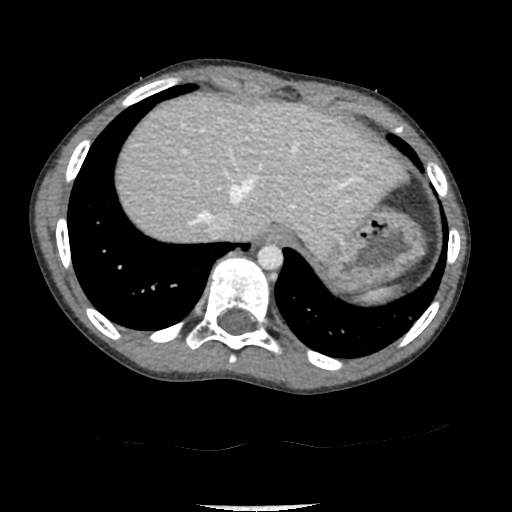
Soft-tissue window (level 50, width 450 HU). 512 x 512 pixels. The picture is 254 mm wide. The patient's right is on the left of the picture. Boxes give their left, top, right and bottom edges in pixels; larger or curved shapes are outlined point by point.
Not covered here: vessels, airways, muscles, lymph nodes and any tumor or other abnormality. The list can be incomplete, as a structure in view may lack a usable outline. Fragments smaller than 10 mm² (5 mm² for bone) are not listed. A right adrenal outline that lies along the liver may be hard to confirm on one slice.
Axial CT, 8-year-old girl, with intravenous contrast.
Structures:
Right lung: outline (186, 85) (193, 88) (157, 101) (129, 130) (115, 156) (111, 176) (113, 191) (127, 221) (154, 242) (177, 246) (221, 242) (234, 245) (213, 260) (201, 294) (178, 321) (160, 329) (127, 327) (107, 317) (88, 298) (78, 280) (68, 233) (70, 197) (92, 145) (117, 116) (159, 92). Liver at outline (189, 94) (212, 95) (245, 104) (300, 102) (353, 127) (402, 164) (410, 181) (387, 192) (322, 261) (290, 225) (280, 222) (271, 222) (258, 237) (248, 240) (168, 242) (156, 239) (137, 227) (124, 210) (116, 189) (116, 164) (131, 133) (154, 108) (167, 100). Spinal canal at left=219, top=307, right=253, bottom=334. Esophagus at left=265, top=224, right=293, bottom=241. The left lung is at outline (287, 248) (305, 261) (334, 300) (355, 308) (380, 308) (400, 300) (421, 288) (432, 277) (442, 255) (444, 265) (429, 304) (418, 317) (409, 313) (405, 317) (411, 323) (406, 331) (376, 351) (344, 357) (327, 355) (307, 345) (290, 328) (280, 311) (274, 290); outline (390, 136) (396, 137) (404, 142) (413, 151) (418, 163) (416, 164) (400, 148) (395, 145) (389, 139). Stomach: outline (379, 207) (398, 209) (412, 217) (426, 236) (427, 254) (416, 266) (393, 279) (354, 291) (339, 291) (328, 279) (325, 267) (335, 251). Spleen: outline (397, 283) (401, 285) (401, 291) (397, 295) (385, 299) (372, 302) (357, 302) (348, 297) (358, 292). The bones are at left=56, top=219, right=69, bottom=267; outline (85, 140) (89, 143) (89, 145) (83, 161) (75, 176) (70, 180) (67, 180) (66, 170) (71, 155) (76, 147); outline (88, 309) (95, 310) (102, 315) (115, 328) (119, 334) (119, 337) (114, 339) (102, 333) (91, 322) (88, 317) (86, 312); outline (168, 79) (175, 79) (175, 82) (172, 85) (148, 95) (138, 101) (128, 105) (124, 105) (123, 102) (125, 99) (142, 86) (155, 81); left=150, top=323, right=181, bottom=342; outline (229, 258) (243, 258) (260, 269) (267, 284) (267, 304) (262, 321) (249, 310) (235, 304) (223, 309) (216, 316) (216, 323) (234, 336) (262, 328) (276, 342) (278, 347) (276, 352) (256, 344) (233, 348) (218, 339) (206, 340) (193, 349) (187, 344) (187, 337) (204, 320) (214, 270); left=308, top=351, right=341, bottom=370; outline (436, 302) (438, 304) (438, 308) (431, 321) (412, 340) (404, 345) (400, 345) (414, 324) (427, 309); left=427, top=165, right=447, bottom=195; left=448, top=230, right=460, bottom=262. Skin surface: outline (205, 58) (244, 61) (367, 88) (400, 107) (437, 149) (455, 180) (465, 207) (469, 256) (461, 291) (449, 318) (429, 346) (412, 361) (367, 383) (324, 393) (290, 393) (230, 379) (166, 381) (138, 373) (113, 359) (91, 342) (62, 310) (44, 279) (30, 233) (30, 201) (43, 166) (68, 132) (99, 104) (159, 70).